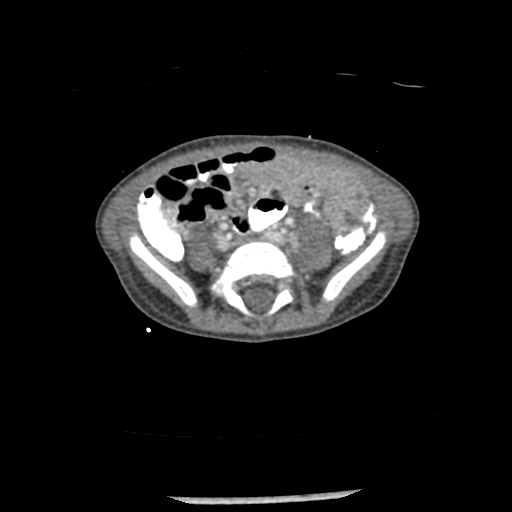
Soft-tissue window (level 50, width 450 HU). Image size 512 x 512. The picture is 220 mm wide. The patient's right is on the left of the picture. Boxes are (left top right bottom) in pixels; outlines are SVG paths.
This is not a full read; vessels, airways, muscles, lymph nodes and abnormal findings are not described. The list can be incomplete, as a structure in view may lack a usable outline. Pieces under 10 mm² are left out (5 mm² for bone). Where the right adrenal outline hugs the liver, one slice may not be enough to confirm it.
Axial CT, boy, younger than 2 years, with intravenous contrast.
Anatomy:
- Large intestine: outline M149 184L157 191L166 213L179 231L183 240L185 253L179 261H173L153 248L144 237L140 228L137 216V199L141 190Z; outline M270 186H277L285 192L290 207L288 212L260 234H250L243 237L235 233L228 223V216L233 213L245 211L255 197Z; (301 197 323 220); outline M369 200H373L377 206V226L367 240L357 250L347 256L340 255L336 251L333 244L334 233L337 230L350 227L358 217L362 208Z; about 10.7 cm² on this slice
- Small intestine: outline M256 145L345 166L363 181L369 196L347 226L332 229L325 221L321 199L308 195L295 209L285 189L271 183L258 191L246 208L221 215L215 222L196 225L184 239L166 210L154 180L171 167Z; about 20.4 cm² on this slice
- Skeleton: outline M135 235L139 238L148 251L161 264L184 281L191 288L195 297V303L193 305H189L184 302L167 281L132 250L130 245V239Z; outline M253 242H267L275 246L285 256L292 273L283 277L254 273L235 280L231 288L241 298L248 312L245 313L230 304L222 293H219L212 287L223 273L231 255L243 245Z; (269 289 292 313); outline M380 232L383 233L384 236V242L381 248L349 278L335 297L330 300L326 299L324 297V292L330 280L362 253Z
- Outer skin contour: outline M210 136L315 138L346 148L392 176L413 199L417 210V229L391 290L373 308L340 325L311 335L275 341H230L194 335L167 327L143 313L124 290L100 244L96 231L98 212L108 193L139 166L177 146Z